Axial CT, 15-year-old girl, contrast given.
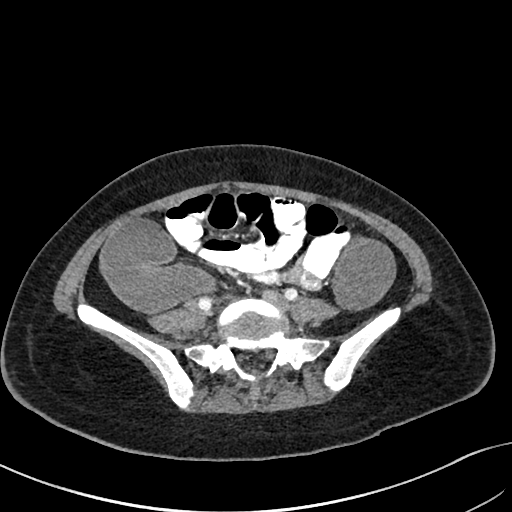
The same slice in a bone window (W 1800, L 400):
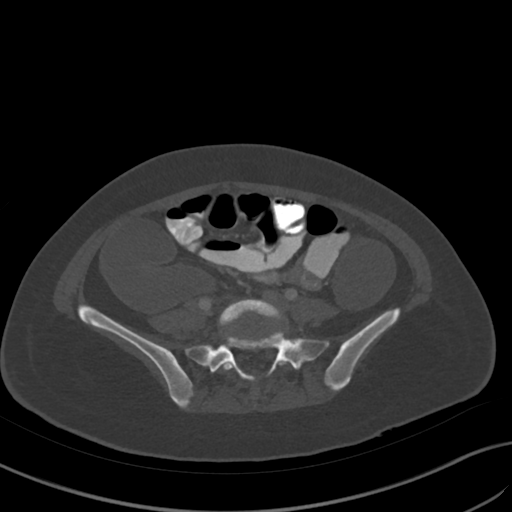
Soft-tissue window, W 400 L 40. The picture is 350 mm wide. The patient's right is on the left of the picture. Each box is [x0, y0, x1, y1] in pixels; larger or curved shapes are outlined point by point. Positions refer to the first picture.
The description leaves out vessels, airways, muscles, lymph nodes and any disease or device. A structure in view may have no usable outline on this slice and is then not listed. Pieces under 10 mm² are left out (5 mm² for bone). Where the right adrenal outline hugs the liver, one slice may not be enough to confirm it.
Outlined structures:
Small bowel at outline 244,190 305,204 323,203 333,208 348,226 350,235 318,291 281,282 261,283 233,267 210,263 185,250 168,231 166,212 177,202 210,191. Large bowel: outline 134,217 156,222 171,238 177,251 170,264 186,263 210,273 215,278 213,292 195,295 154,314 146,314 121,300 104,279 98,257 111,231 122,221; outline 353,235 365,236 389,247 395,255 396,275 389,289 374,304 360,309 347,310 336,302 331,281 340,254. The bone is at outline 80,305 86,305 95,309 143,338 169,350 192,384 192,394 188,398 189,402 187,405 181,407 171,398 168,385 162,373 141,350 117,334 83,321 78,314 78,307; outline 279,331 287,339 322,339 326,340 328,344 322,353 319,353 312,360 303,361 297,369 289,362 286,362 281,365 277,364 269,374 268,372 278,352 276,347 256,346 254,348 243,348 230,346 229,350 237,366 244,373 253,376 252,380 241,377 233,367 227,370 220,366 212,372 208,366 198,363 186,353 187,348 202,345 209,345 216,349 222,344 227,344 229,336 236,337 239,340 255,341 269,337; outline 244,299 262,300 271,304 278,310 279,317 267,316 255,311 248,310 244,311 238,317 230,322 221,324 219,320 222,312 230,304; outline 396,308 399,309 397,319 365,348 352,369 349,381 338,390 333,390 325,383 324,378 326,369 336,356 342,343 384,312. Body surface (skin): outline 220,144 278,146 331,160 388,188 420,211 452,247 487,308 495,339 495,357 485,384 466,399 364,441 309,455 258,461 184,461 129,453 63,429 22,405 1,381 1,333 20,284 40,250 87,200 128,170 169,152.